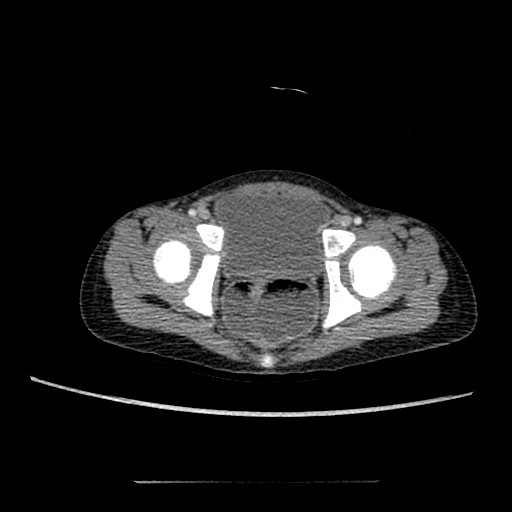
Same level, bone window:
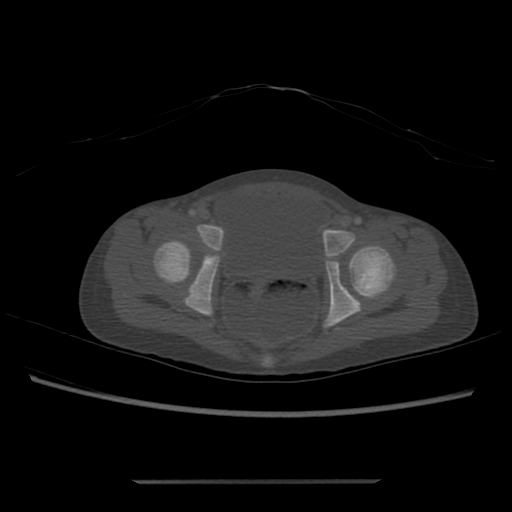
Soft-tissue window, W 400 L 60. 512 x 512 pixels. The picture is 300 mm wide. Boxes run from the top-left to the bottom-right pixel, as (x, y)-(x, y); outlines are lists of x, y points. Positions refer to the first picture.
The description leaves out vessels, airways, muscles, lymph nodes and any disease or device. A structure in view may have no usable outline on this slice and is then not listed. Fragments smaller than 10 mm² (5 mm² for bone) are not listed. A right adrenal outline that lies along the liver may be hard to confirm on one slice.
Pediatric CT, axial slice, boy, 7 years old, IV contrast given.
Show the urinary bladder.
Outline (235, 193) (287, 194) (326, 204) (330, 219) (319, 235) (320, 273) (224, 273) (225, 230) (214, 211) (214, 204) (219, 198).
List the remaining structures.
Rectum: outline (258, 275) (297, 276) (312, 283) (319, 302) (314, 329) (270, 348) (258, 347) (230, 335) (220, 311) (220, 299) (226, 282)
Right femoral head: outline (171, 241) (177, 241) (188, 249) (189, 270) (187, 277) (184, 279) (174, 282) (166, 282) (159, 279) (155, 274) (153, 269) (152, 257) (154, 251) (159, 246)
Left femoral head: outline (369, 245) (377, 245) (384, 248) (390, 254) (396, 266) (396, 273) (391, 284) (382, 293) (374, 297) (364, 297) (360, 295) (352, 286) (349, 275) (349, 265) (353, 255) (361, 248)
Other bones: outline (208, 254) (219, 256) (219, 261) (211, 288) (212, 290) (210, 302) (212, 313) (210, 315) (196, 311) (186, 305) (183, 300) (189, 294) (188, 288) (195, 279) (202, 265) (204, 256); outline (203, 223) (220, 227) (223, 230) (223, 237) (219, 250) (216, 251) (208, 247) (199, 234) (198, 227); outline (326, 229) (343, 230) (346, 232) (350, 232) (355, 238) (344, 251) (337, 255) (328, 257) (325, 254) (326, 253) (322, 236) (323, 231); outline (326, 260) (338, 262) (339, 280) (341, 284) (360, 303) (360, 310) (358, 312) (353, 313) (341, 321) (328, 327) (324, 326) (330, 305) (330, 283) (326, 270)
Outer skin contour: outline (266, 169) (309, 174) (362, 203) (411, 216) (437, 230) (460, 257) (473, 287) (477, 314) (469, 334) (434, 349) (335, 371) (295, 375) (224, 373) (118, 347) (92, 334) (80, 311) (82, 277) (99, 240) (119, 218) (145, 204) (186, 194) (222, 178)